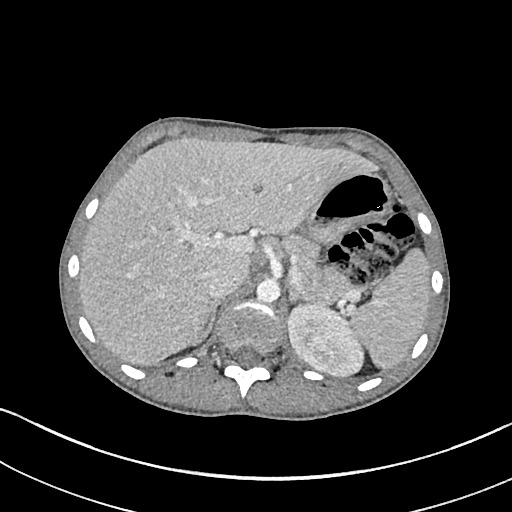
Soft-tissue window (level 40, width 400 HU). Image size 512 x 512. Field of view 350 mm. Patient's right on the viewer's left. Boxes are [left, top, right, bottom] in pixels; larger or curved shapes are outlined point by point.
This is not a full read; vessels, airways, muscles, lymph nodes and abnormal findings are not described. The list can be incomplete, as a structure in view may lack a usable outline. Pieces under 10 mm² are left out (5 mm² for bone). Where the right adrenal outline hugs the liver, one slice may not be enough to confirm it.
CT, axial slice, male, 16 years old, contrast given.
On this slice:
| Structure | Location |
|---|---|
| Spinal canal | [232, 345, 261, 368] |
| Liver | outline 181,138 342,148 371,161 378,168 351,173 335,181 290,231 257,234 244,281 231,293 211,299 191,341 152,363 133,364 108,349 86,317 78,293 83,247 100,204 125,172 150,149; 171.1 cm² |
| Spleen | outline 412,248 422,251 429,269 427,318 419,337 402,360 393,367 381,368 374,363 350,321 353,314 372,298 374,287 404,260; 27.6 cm² |
| Stomach | outline 359,173 376,174 386,182 391,193 391,205 388,210 377,219 354,224 327,243 320,244 308,237 303,227 316,203 334,184; 18.2 cm² |
| Pancreas | outline 291,234 301,236 316,244 320,248 316,265 319,268 328,268 339,273 350,282 350,289 341,294 329,305 318,304 306,299 300,284 297,257 284,249 281,244 281,241; 11.1 cm² |
| Large intestine | outline 394,202 405,207 417,228 417,235 415,243 387,271 369,284 355,285 333,267 321,264 320,255 327,245 358,224 379,220 390,210; 21.3 cm² |
| Right adrenal gland | outline 213,299 216,299 220,302 216,309 213,326 207,337 201,343 194,347 192,343 204,321 209,306; 2.4 cm² |
| Left kidney | outline 299,304 323,306 343,317 363,351 363,363 355,373 343,377 335,376 306,363 295,353 290,343 287,326 292,309; 19.0 cm² |
| Bones | [68, 255, 79, 276]; [79, 317, 94, 341]; [86, 199, 97, 218]; outline 124,364 141,371 144,374 144,376 139,379 130,377 121,368; [177, 357, 196, 367]; outline 230,365 238,366 243,370 249,370 254,367 262,367 267,370 269,373 269,377 263,380 256,379 253,381 247,389 245,395 242,396 237,381 233,377 227,376 224,373 225,369; outline 248,302 251,304 257,303 266,306 272,311 273,314 270,315 262,311 261,309 256,309 249,305 240,307 238,309 235,308; [304, 371, 322, 379]; [358, 378, 381, 391]; outline 424,334 427,337 425,347 417,356 413,357 413,347 420,337; [418, 213, 431, 233]; [431, 271, 442, 292] |
| Skin surface | outline 169,117 225,120 262,128 349,127 373,134 393,150 412,175 435,216 449,275 449,303 441,337 429,360 409,381 370,405 316,419 204,416 170,411 143,401 117,386 93,366 76,344 64,317 59,284 62,248 80,204 114,155 141,128 |